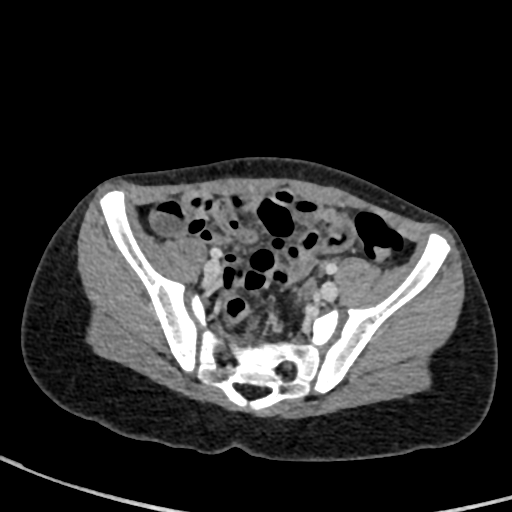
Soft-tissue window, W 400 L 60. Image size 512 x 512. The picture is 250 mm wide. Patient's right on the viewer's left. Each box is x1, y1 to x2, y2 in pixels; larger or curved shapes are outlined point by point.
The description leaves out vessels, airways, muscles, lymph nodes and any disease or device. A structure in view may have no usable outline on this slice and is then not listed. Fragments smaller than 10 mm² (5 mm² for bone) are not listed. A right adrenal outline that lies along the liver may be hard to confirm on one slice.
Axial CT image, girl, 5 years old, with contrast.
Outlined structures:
[{"structure": "large bowel", "location": ["outline [165, 198, 174, 198, 179, 201, 187, 217, 185, 231, 182, 235, 178, 237, 168, 237, 158, 233, 152, 228, 149, 222, 150, 209, 157, 201]", "outline [225, 291, 231, 291, 241, 295, 246, 300, 249, 310, 253, 314, 259, 314, 259, 323, 254, 329, 246, 329, 247, 321, 245, 319, 235, 325, 229, 325, 225, 321, 222, 309, 222, 296]", "outline [363, 210, 368, 210, 379, 215, 403, 236, 403, 248, 401, 251, 396, 251, 387, 263, 378, 264, 367, 257, 363, 251, 361, 242, 354, 227, 355, 215]"]},
{"structure": "small bowel", "location": ["outline [279, 188, 346, 212, 353, 226, 354, 245, 344, 252, 319, 254, 314, 266, 293, 285, 272, 282, 256, 292, 224, 287, 221, 279, 224, 255, 232, 251, 247, 258, 254, 244, 234, 240, 214, 245, 190, 234, 187, 230, 189, 218, 181, 196, 190, 190, 204, 190, 220, 197, 257, 194]"]},
{"structure": "bone", "location": ["outline [113, 191, 123, 193, 129, 228, 148, 263, 161, 276, 184, 287, 183, 304, 196, 330, 194, 366, 189, 371, 180, 365, 172, 353, 146, 287, 112, 237, 100, 200]", "x1=192 y1=296 x2=205 y2=325", "outline [207, 331, 216, 340, 211, 353, 215, 369, 225, 372, 234, 371, 240, 364, 236, 352, 242, 350, 262, 348, 265, 345, 313, 346, 318, 351, 319, 360, 315, 374, 309, 382, 309, 391, 304, 395, 286, 397, 266, 407, 255, 409, 250, 403, 266, 397, 273, 389, 265, 384, 235, 381, 231, 386, 246, 403, 242, 406, 233, 402, 220, 387, 207, 384, 198, 377, 203, 334] with a hole [284, 358, 297, 364, 296, 379, 281, 381, 273, 373, 271, 369]", "outline [334, 310, 337, 312, 337, 322, 333, 332, 324, 343, 320, 345, 315, 344, 312, 341, 314, 335, 314, 321, 317, 318]", "outline [431, 234, 442, 237, 450, 248, 434, 276, 378, 326, 343, 377, 333, 387, 325, 392, 316, 390, 318, 375, 326, 354, 340, 339, 349, 317, 348, 310, 375, 307, 391, 295, 416, 266]"]},
{"structure": "body surface (skin)", "location": ["outline [247, 156, 291, 157, 332, 166, 435, 214, 452, 227, 483, 288, 497, 342, 493, 397, 485, 417, 473, 432, 452, 445, 394, 457, 334, 463, 272, 461, 240, 451, 199, 453, 131, 439, 72, 415, 39, 388, 22, 356, 22, 313, 32, 277, 46, 246, 79, 201, 94, 187, 115, 176]"]}]